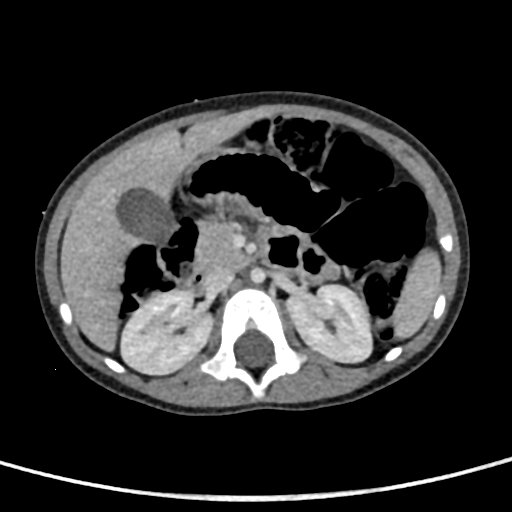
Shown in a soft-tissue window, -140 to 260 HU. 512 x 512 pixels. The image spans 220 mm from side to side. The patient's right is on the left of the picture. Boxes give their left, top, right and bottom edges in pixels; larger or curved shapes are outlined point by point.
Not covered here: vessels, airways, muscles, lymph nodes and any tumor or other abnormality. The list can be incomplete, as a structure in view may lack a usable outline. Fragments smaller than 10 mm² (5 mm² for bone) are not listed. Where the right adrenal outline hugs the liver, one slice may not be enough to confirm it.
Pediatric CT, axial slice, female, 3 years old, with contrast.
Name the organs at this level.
Liver, gallbladder, large bowel, right kidney, duodenum, small bowel, pancreas, stomach, vertebral canal, left kidney and spleen.
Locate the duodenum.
At left=186, top=269, right=207, bottom=296; left=262, top=232, right=301, bottom=269.
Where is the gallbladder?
Outline (133, 186) (150, 188) (161, 195) (167, 202) (172, 214) (173, 226) (164, 239) (150, 241) (134, 237) (123, 230) (116, 220) (114, 213) (116, 199) (124, 189).
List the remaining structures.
- Liver: outline (260, 109) (275, 111) (257, 117) (199, 152) (178, 174) (167, 197) (146, 185) (126, 186) (115, 196) (113, 218) (124, 234) (137, 241) (125, 253) (117, 278) (114, 347) (106, 350) (97, 345) (76, 322) (61, 277) (66, 229) (83, 192) (108, 164) (146, 140) (171, 131) (185, 133) (194, 124) (213, 118)
- Large bowel: outline (185, 215) (195, 220) (199, 236) (193, 267) (183, 285) (154, 295) (124, 318) (119, 318) (118, 280) (128, 252) (139, 242) (159, 244) (165, 241) (175, 229) (177, 220); outline (276, 114) (328, 119) (339, 125) (343, 132) (353, 130) (392, 158) (398, 178) (414, 183) (423, 192) (428, 207) (426, 236) (409, 265) (394, 311) (394, 335) (391, 339) (382, 341) (375, 336) (351, 272) (328, 257) (316, 241) (316, 231) (341, 207) (342, 196) (323, 183) (319, 176) (315, 181) (293, 167) (273, 148) (258, 145) (243, 136) (251, 123)
- Right kidney: outline (176, 290) (191, 294) (191, 310) (195, 315) (209, 313) (212, 316) (209, 337) (192, 359) (173, 371) (151, 375) (132, 368) (120, 353) (121, 335) (127, 321) (149, 300)
- Small bowel: outline (228, 150) (273, 154) (314, 184) (326, 186) (341, 197) (340, 206) (313, 233) (324, 255) (339, 267) (338, 279) (313, 286) (300, 270) (303, 245) (300, 233) (296, 230) (275, 231) (259, 238) (256, 229) (260, 221) (238, 195) (231, 195) (221, 205) (207, 207) (191, 198) (187, 181) (195, 164) (206, 156)
- Pancreas: left=196, top=222, right=249, bottom=270
- Stomach: left=229, top=196, right=248, bottom=213
- Vertebral canal: left=237, top=334, right=271, bottom=365
- Left kidney: outline (330, 284) (353, 291) (367, 316) (372, 348) (362, 361) (342, 362) (319, 353) (302, 338) (290, 317) (287, 300) (291, 296) (315, 300) (319, 289)
- Spleen: outline (428, 248) (437, 254) (440, 263) (440, 281) (437, 293) (431, 309) (420, 327) (411, 335) (398, 338) (395, 328) (396, 311) (416, 258)
- Bone: left=60, top=304, right=71, bottom=323; left=105, top=359, right=123, bottom=372; outline (247, 289) (261, 291) (271, 299) (276, 307) (285, 340) (301, 360) (296, 371) (286, 372) (271, 380) (260, 396) (256, 396) (250, 386) (238, 377) (229, 376) (222, 380) (202, 370) (202, 365) (211, 360) (220, 349) (226, 304) (235, 294) with a hole (247, 329) (261, 330) (274, 343) (277, 362) (266, 372) (259, 385) (256, 385) (245, 371) (235, 367) (233, 343); left=386, top=348, right=401, bottom=360; left=434, top=295, right=445, bottom=318; left=440, top=235, right=452, bottom=250
- Body surface (skin): outline (260, 90) (311, 92) (358, 104) (410, 132) (437, 158) (459, 195) (469, 237) (469, 278) (457, 319) (443, 343) (417, 369) (370, 395) (331, 407) (305, 411) (261, 409) (200, 417) (170, 413) (113, 393) (86, 376) (65, 355) (46, 322) (35, 273) (37, 236) (46, 207) (67, 174) (90, 151) (127, 126) (184, 102)